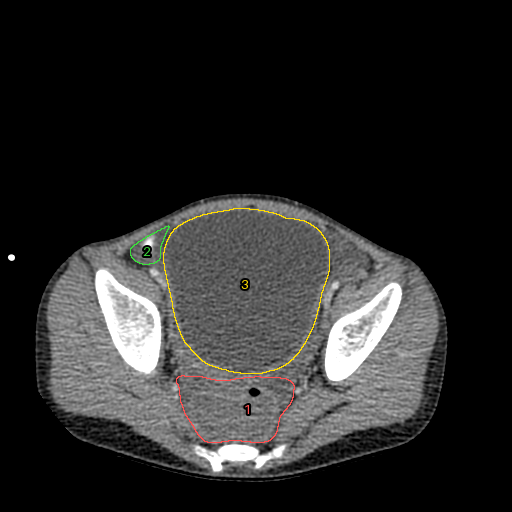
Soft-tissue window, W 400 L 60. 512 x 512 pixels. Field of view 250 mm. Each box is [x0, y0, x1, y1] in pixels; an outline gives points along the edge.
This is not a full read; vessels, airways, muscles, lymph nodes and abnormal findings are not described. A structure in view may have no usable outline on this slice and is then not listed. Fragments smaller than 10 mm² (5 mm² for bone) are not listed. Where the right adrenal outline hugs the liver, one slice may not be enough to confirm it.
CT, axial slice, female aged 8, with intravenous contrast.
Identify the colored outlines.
1: rectum
2: small bowel
3: bladder
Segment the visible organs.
| Organ or tissue | Where |
|---|---|
| Small bowel | outline 168,225 169,227 160,247 159,260 154,263 142,264 135,261 131,257 130,248 134,244 146,236 |
| Bladder | outline 233,208 264,210 304,220 321,232 329,249 328,275 305,343 288,363 262,373 218,368 202,361 190,349 174,317 164,270 164,247 174,228 196,216 |
| Rectum | outline 181,375 216,380 254,376 286,378 294,385 293,397 280,416 277,431 270,440 207,442 197,434 184,413 176,383 176,378 |
| Bone | outline 100,269 107,270 124,287 149,300 159,314 161,327 159,355 155,367 149,373 140,372 131,366 122,357 112,340 95,287 96,273; outline 230,444 246,445 252,447 257,450 257,454 259,456 261,456 267,451 271,451 280,446 282,446 283,448 278,456 273,455 266,460 260,467 256,467 256,462 254,458 245,461 232,461 224,459 220,463 222,467 218,471 213,470 207,458 196,452 202,451 200,448 196,449 196,446 198,446 201,449 204,449 208,455 210,452 217,453 221,447; outline 390,283 396,283 400,287 401,298 387,329 351,374 341,380 331,380 325,370 325,353 329,333 334,324 371,301 |
| Body surface (skin) | outline 232,193 270,194 306,204 406,257 425,274 443,309 447,350 437,405 428,423 411,440 379,455 302,476 271,481 223,481 159,469 91,447 77,438 52,410 36,379 34,339 42,294 59,266 88,244 133,230 194,201 |